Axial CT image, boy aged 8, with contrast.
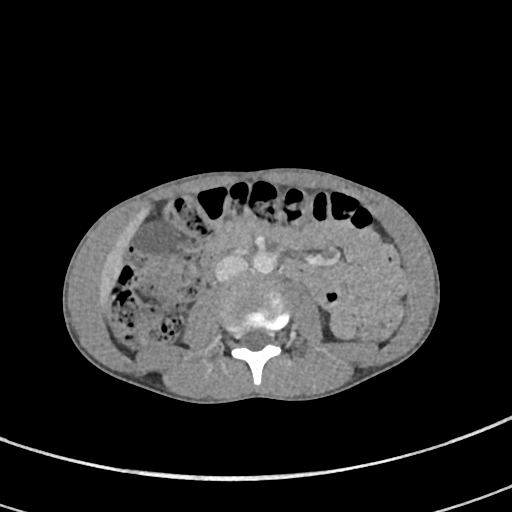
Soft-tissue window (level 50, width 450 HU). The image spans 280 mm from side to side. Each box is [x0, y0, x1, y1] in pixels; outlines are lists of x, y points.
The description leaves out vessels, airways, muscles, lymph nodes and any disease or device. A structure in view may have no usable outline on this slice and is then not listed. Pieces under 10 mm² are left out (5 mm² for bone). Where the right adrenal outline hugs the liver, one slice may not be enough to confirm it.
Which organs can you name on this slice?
Liver, large intestine, gallbladder, duodenum and small intestine.
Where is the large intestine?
Outline 246,179 287,184 308,192 339,190 349,193 364,203 374,222 360,230 317,222 293,231 250,217 228,219 207,247 202,262 205,286 189,306 175,342 153,343 133,350 118,341 106,323 104,310 128,244 150,255 175,253 183,238 179,229 161,216 165,203 181,194; [355, 325, 391, 343]; about 49.5 cm² on this slice.
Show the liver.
Outline 148,204 150,205 149,209 125,244 117,274 102,311 100,304 100,281 102,270 108,255 122,231 131,220; about 3.7 cm² on this slice.
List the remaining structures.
Gallbladder: [132, 220, 180, 253]; about 3.9 cm² on this slice
Duodenum: [204, 254, 223, 280]
Small intestine: outline 233,218 248,218 297,233 315,224 357,231 373,227 383,242 396,247 403,263 407,299 401,323 394,331 384,325 362,323 351,339 337,338 329,327 330,313 319,305 304,285 285,275 280,264 286,258 294,258 313,266 330,266 347,258 344,251 337,246 313,249 278,247 270,245 263,235 259,235 250,248 207,254 221,228; about 33.2 cm² on this slice
Skeleton: outline 267,346 275,346 279,349 279,352 273,357 271,357 264,364 261,371 261,379 258,383 256,383 254,381 249,364 243,359 235,357 232,352 237,348 246,348 252,351 259,351; [249, 313, 287, 329]
Outer skin contour: outline 276,168 317,170 365,186 394,200 417,223 435,260 439,306 429,334 406,359 352,387 316,399 286,401 256,397 225,403 193,403 113,377 80,352 64,318 64,279 76,247 105,212 141,192 180,178 212,172 255,173